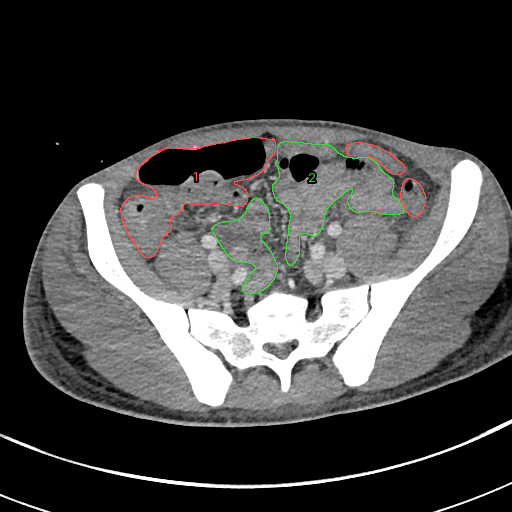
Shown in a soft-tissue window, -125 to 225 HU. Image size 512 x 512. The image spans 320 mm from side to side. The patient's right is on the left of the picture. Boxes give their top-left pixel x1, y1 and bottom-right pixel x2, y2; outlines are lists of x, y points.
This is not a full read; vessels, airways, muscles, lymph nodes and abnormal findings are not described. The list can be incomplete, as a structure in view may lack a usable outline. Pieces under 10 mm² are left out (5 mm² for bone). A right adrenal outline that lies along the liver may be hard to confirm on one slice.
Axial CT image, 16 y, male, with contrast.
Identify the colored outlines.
1: large intestine
2: small intestine
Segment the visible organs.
| Label | Position |
|---|---|
| Small intestine | outline [254, 198, 260, 199, 268, 209, 270, 229, 268, 233, 263, 233, 260, 237, 273, 254, 277, 271, 267, 287, 258, 293, 250, 294, 245, 293, 242, 286, 255, 267, 251, 263, 231, 259, 211, 228, 219, 222, 239, 218]; outline [283, 141, 328, 144, 344, 156, 374, 160, 393, 179, 392, 194, 399, 200, 403, 213, 355, 212, 347, 203, 352, 191, 349, 189, 328, 207, 323, 225, 315, 236, 299, 235, 299, 254, 289, 265, 285, 251, 290, 214, 272, 191, 272, 184, 279, 176, 275, 165, 277, 146] |
| Large intestine | outline [246, 137, 273, 138, 275, 141, 275, 152, 264, 169, 257, 175, 234, 182, 246, 190, 246, 203, 243, 206, 185, 203, 182, 210, 170, 219, 171, 229, 162, 238, 155, 254, 143, 256, 128, 235, 120, 212, 123, 202, 131, 196, 153, 198, 156, 195, 153, 189, 136, 179, 138, 166, 166, 147, 199, 148]; outline [354, 142, 372, 144, 389, 152, 404, 165, 405, 170, 400, 174, 393, 174, 370, 156, 348, 155, 346, 153, 345, 147, 347, 144]; x1=400 y1=178 x2=425 y2=216 |
| Bones | outline [463, 160, 473, 162, 481, 173, 477, 206, 471, 223, 453, 249, 411, 291, 387, 329, 365, 382, 357, 386, 348, 385, 334, 363, 333, 357, 344, 336, 336, 340, 324, 355, 298, 359, 290, 370, 286, 391, 282, 390, 278, 374, 269, 366, 259, 364, 239, 368, 231, 364, 218, 348, 205, 345, 231, 376, 223, 401, 215, 406, 196, 397, 184, 369, 145, 312, 96, 269, 89, 255, 86, 220, 77, 193, 83, 185, 90, 183, 103, 189, 104, 216, 116, 257, 126, 275, 142, 292, 156, 300, 180, 305, 186, 315, 190, 308, 216, 311, 227, 315, 238, 327, 247, 328, 250, 325, 249, 309, 274, 293, 304, 299, 307, 302, 304, 319, 315, 322, 323, 313, 321, 300, 326, 293, 366, 284, 369, 311, 373, 283, 407, 276, 430, 254, 446, 218, 451, 172] with a hole [293, 338, 299, 345, 283, 360, 262, 349, 267, 341, 281, 342] |
| Skin surface | outline [259, 118, 344, 122, 422, 144, 455, 148, 480, 160, 496, 178, 511, 205, 510, 358, 466, 379, 396, 403, 309, 421, 250, 427, 189, 427, 130, 417, 79, 401, 49, 382, 35, 367, 26, 349, 22, 311, 26, 281, 38, 242, 65, 196, 98, 170, 176, 134, 210, 124] |